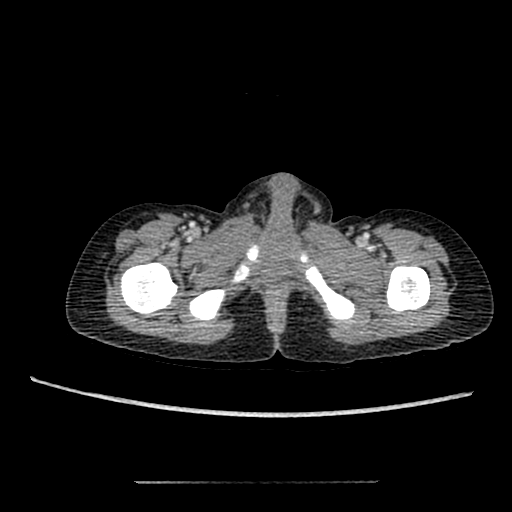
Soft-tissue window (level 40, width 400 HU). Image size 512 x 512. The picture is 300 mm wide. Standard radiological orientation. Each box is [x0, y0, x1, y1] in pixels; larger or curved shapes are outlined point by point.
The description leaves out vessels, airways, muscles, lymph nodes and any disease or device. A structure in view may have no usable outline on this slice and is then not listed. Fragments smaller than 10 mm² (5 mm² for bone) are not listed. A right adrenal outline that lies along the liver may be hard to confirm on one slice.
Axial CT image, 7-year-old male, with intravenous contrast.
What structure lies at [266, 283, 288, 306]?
Rectum.
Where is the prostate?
At [262, 254, 291, 280].
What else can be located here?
- Right proximal femur: [121, 262, 177, 313]
- Left proximal femur: [387, 266, 430, 311]
- Other bones: [190, 289, 224, 319]; [234, 265, 248, 281]; [247, 246, 257, 260]; [299, 251, 309, 261]; outline 313,266 321,275 325,284 330,289 353,304 354,310 350,317 346,319 338,319 330,313 321,294 306,276 306,271
- Skin surface: outline 276,173 290,174 315,187 340,216 367,216 383,210 407,209 423,212 448,225 469,246 487,276 493,300 493,312 487,327 470,339 438,351 337,364 310,364 282,357 255,363 167,359 106,345 72,327 66,313 70,279 87,243 110,217 145,203 188,204 217,209 251,182